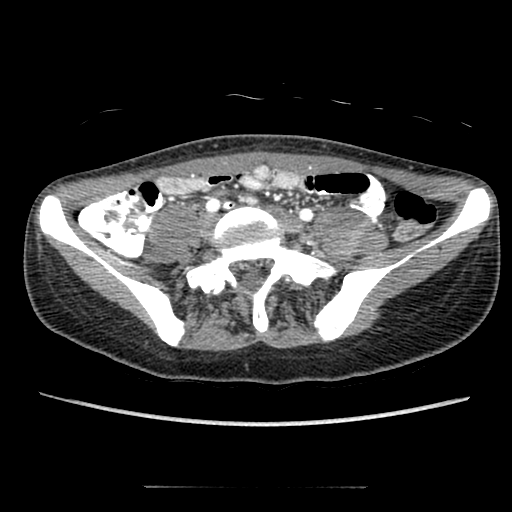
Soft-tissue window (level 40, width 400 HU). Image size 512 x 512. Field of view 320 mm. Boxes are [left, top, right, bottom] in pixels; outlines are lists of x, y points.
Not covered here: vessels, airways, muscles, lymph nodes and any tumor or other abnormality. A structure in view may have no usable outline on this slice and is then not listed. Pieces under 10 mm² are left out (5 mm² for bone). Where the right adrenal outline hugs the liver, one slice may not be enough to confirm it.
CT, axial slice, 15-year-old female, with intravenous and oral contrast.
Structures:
| Structure | Location |
|---|---|
| Small intestine | outline 260,165 304,175 366,173 382,184 385,204 382,211 373,216 353,207 350,204 353,198 350,196 326,196 293,189 265,189 250,196 230,198 212,192 191,198 169,199 157,178 162,174 190,178 237,174; 21.2 cm² |
| Large intestine | outline 148,179 152,179 157,184 165,196 165,201 149,218 144,248 139,257 131,258 111,250 80,226 77,217 85,206; [391, 184, 439, 242]; 24.1 cm² |
| Bones | outline 48,196 53,196 59,201 67,224 86,247 122,275 153,286 167,297 173,314 183,324 183,333 175,345 167,343 160,337 153,320 138,299 124,283 99,261 42,230 40,207; outline 272,238 277,238 280,245 288,250 295,250 324,262 333,269 333,272 325,277 316,277 307,285 295,281 286,273 280,276 271,285 264,299 263,305 267,317 267,328 264,331 259,331 254,326 254,295 270,274 274,265 272,258 232,261 228,269 235,283 226,281 223,288 216,293 206,292 198,285 192,287 189,284 188,272 220,257 225,248; outline 243,207 258,208 268,213 275,220 277,224 276,229 268,228 262,221 254,221 244,225 230,227 220,237 215,237 214,230 220,219 229,211; outline 409,254 413,255 408,260 392,268 368,292 362,300 353,320 340,335 333,339 325,339 320,335 315,325 316,317 339,292 347,274 370,268 384,268 400,262; outline 477,188 483,189 489,198 489,213 487,217 473,227 460,231 432,244 424,250 417,252 416,250 418,248 425,244 429,244 438,238 456,220 469,194 471,191 |
| Skin surface | outline 228,134 294,134 324,138 458,170 480,179 495,196 499,213 499,280 486,316 463,340 422,361 344,381 293,385 163,379 121,365 48,328 32,307 23,269 26,223 38,195 49,184 69,174 176,144 |